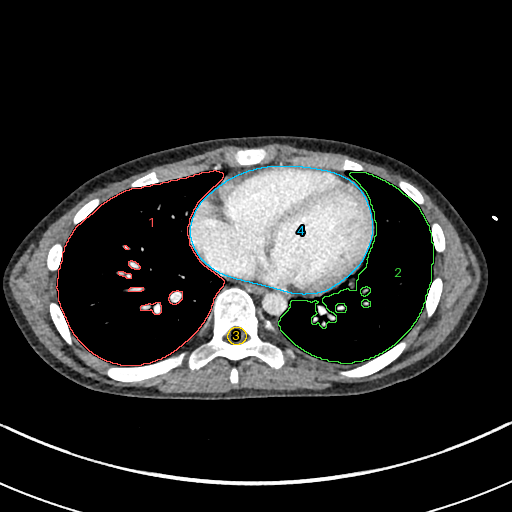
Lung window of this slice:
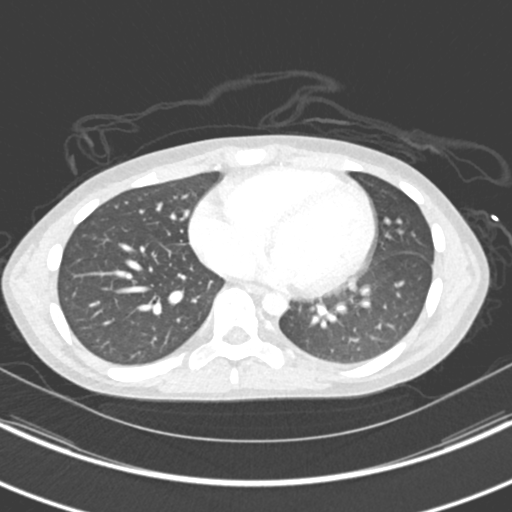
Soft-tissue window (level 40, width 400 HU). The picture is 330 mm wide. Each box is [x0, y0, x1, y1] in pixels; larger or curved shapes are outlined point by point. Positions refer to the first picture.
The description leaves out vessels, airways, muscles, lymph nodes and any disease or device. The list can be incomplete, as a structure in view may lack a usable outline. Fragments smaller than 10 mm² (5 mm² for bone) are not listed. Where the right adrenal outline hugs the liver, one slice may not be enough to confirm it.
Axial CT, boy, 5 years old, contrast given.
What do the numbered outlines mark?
1: right lung
2: left lung
3: spinal canal
4: heart
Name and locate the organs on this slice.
Spinal canal: [227, 327, 246, 344]
Right lung: outline 213,170 222,172 223,177 197,203 187,227 189,244 199,260 224,280 204,322 176,350 150,363 120,365 93,354 73,334 58,301 58,269 64,246 73,230 101,204 125,190 with a hole 131,260 140,267 132,268 128,264 with a hole 177,290 182,292 182,298 173,304 168,298 with a hole 156,302 161,306 158,314 151,309 140,309 142,305
Left lung: outline 350,172 366,172 385,180 419,207 431,232 433,263 425,302 411,328 394,345 374,357 340,363 321,359 295,345 280,330 278,321 291,300 316,300 317,313 311,322 318,322 324,328 328,321 334,322 336,316 326,308 322,298 346,288 356,289 358,274 366,266 376,234 376,223 366,192 349,175 with a hole 366,286 370,291 364,296 360,290 with a hole 338,303 344,304 344,312 335,310
Heart: outline 267,166 302,166 334,172 353,182 365,196 372,219 367,251 347,277 325,291 291,293 236,279 211,268 194,249 190,225 200,202 226,180
Esophagus: [245, 284, 263, 293]
Bones: [47, 244, 61, 270]; outline 53,303 59,308 65,320 71,340 70,343 67,342 61,335 52,319 49,308 50,305; outline 95,199 98,201 97,205 84,218 75,223 74,217 78,211 88,202; outline 182,354 183,356 180,363 164,373 143,380 124,382 116,380 108,374 108,371 111,368 131,368 148,366 165,360 178,358; [132, 172, 158, 186]; outline 235,288 245,292 251,299 254,316 257,320 258,338 263,343 278,349 283,357 283,363 276,368 253,355 239,359 217,355 200,367 192,369 189,365 191,355 213,338 214,308 218,297 226,290 with a hole 233,325 242,327 251,338 238,345 224,342 221,337; [230, 369, 237, 382]; [237, 150, 264, 164]; outline 401,343 404,343 405,346 399,355 377,371 359,377 351,377 344,375 342,373 353,370 370,362; [343, 160, 361, 169]; outline 401,182 405,182 413,186 421,194 423,201 419,203 408,195 401,188; [426, 278, 442, 315]; [432, 224, 445, 251]
Skin surface: outline 251,136 320,138 373,150 416,171 447,200 477,241 487,269 483,299 471,323 452,348 433,365 409,379 366,393 326,397 132,397 90,389 49,365 20,330 1,292 1,275 27,235 81,185 120,164 187,144